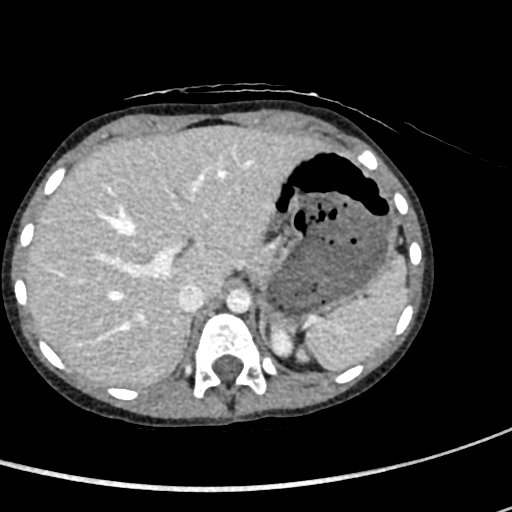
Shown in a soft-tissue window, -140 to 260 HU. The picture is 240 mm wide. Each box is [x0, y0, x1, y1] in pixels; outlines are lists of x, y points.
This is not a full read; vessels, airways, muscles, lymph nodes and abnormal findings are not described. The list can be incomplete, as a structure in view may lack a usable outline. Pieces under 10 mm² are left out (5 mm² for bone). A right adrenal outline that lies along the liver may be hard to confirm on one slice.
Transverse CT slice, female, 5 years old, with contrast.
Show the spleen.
Outline 399,253 405,261 407,299 389,336 373,352 348,367 331,370 321,365 307,346 307,330 332,310 367,289; 13.3 cm².
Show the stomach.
Outline 327,151 349,157 381,187 395,216 395,244 386,264 368,286 338,305 319,313 312,312 294,326 288,326 273,318 263,301 266,282 294,238 294,231 288,223 278,231 271,228 278,195 285,178 299,163; 35.1 cm².
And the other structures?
- Spinal canal: outline 224,355 230,355 237,358 240,366 237,376 234,379 228,381 220,378 213,369 214,363 221,356
- Liver: outline 202,127 282,132 322,140 331,148 311,153 285,174 277,189 263,240 227,274 216,296 207,297 193,283 179,289 177,306 186,314 182,346 174,368 162,380 146,386 94,383 64,361 41,334 32,315 25,268 40,217 66,175 92,152 116,142 168,136; 103.2 cm²
- Pancreas: outline 260,250 270,253 278,253 273,262 273,267 271,271 262,281 260,281 246,266 244,266 245,262 252,255; 1.4 cm²
- Right adrenal gland: outline 191,317 192,321 187,345 182,360 179,363 185,343 189,320
- Left adrenal gland: [259, 309, 270, 347]
- Left kidney: outline 273,323 284,329 294,343 302,344 305,347 311,358 311,360 308,363 298,363 294,355 287,359 284,359 273,352 270,342 270,327; 2.0 cm²
- Bones: [15, 280, 26, 304]; [20, 224, 33, 246]; [40, 341, 63, 368]; [44, 168, 64, 194]; [108, 388, 137, 400]; outline 220,314 229,314 240,319 251,335 259,355 260,373 265,382 265,389 261,394 247,384 236,383 244,364 239,357 230,353 220,355 211,363 211,369 219,379 219,383 207,387 201,397 194,394 197,369 196,352 200,338 207,322; [262, 358, 275, 373]; [336, 365, 362, 383]; [358, 150, 377, 169]; [394, 193, 407, 213]; [396, 306, 412, 334]; [410, 242, 421, 264]
- Skin surface: outline 267,95 320,104 350,118 380,146 417,196 431,239 433,286 427,312 410,346 398,362 365,391 332,407 298,417 156,430 103,417 72,403 31,364 1,310 1,243 32,182 56,148 75,129 107,112 145,102